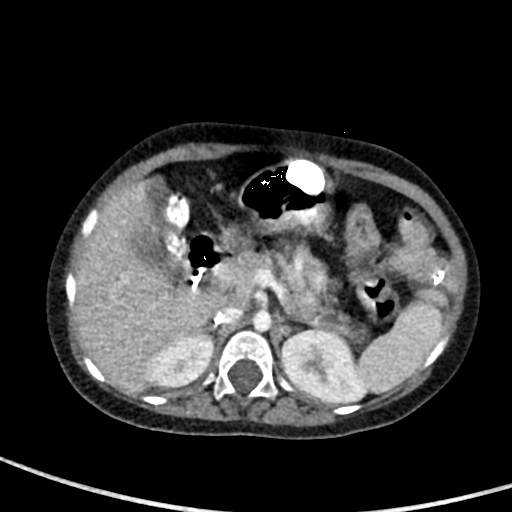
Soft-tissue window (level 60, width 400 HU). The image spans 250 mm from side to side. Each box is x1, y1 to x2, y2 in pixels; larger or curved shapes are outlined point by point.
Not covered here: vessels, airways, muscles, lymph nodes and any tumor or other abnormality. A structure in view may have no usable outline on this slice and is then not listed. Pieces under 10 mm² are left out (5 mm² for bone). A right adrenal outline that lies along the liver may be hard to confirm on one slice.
Transverse CT slice, 3 y, male, with contrast.
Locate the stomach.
Outline [296, 158, 309, 160, 330, 177, 334, 206, 328, 222, 318, 231, 257, 235, 253, 249, 220, 259, 217, 249, 219, 234, 228, 224, 242, 223, 249, 217, 239, 204, 242, 185, 259, 170].
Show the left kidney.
Outline [307, 330, 333, 332, 345, 341, 363, 386, 363, 396, 359, 400, 350, 403, 326, 401, 302, 391, 289, 379, 282, 362, 282, 348, 287, 340].
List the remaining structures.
Liver: outline [154, 176, 157, 178, 154, 209, 159, 232, 156, 234, 147, 228, 134, 229, 130, 235, 134, 256, 170, 284, 183, 285, 195, 293, 213, 290, 219, 297, 220, 307, 203, 328, 178, 334, 156, 349, 142, 370, 147, 390, 133, 392, 110, 382, 82, 347, 76, 319, 77, 275, 89, 234, 106, 203]
Gallbladder: outline [138, 230, 147, 230, 151, 232, 161, 246, 179, 262, 182, 270, 182, 279, 179, 283, 173, 283, 169, 281, 144, 263, 136, 255, 132, 246, 132, 235]
Right kidney: outline [198, 332, 206, 333, 213, 338, 214, 350, 206, 367, 196, 379, 173, 388, 157, 387, 146, 380, 144, 376, 146, 365, 160, 348, 178, 336]
Large intestine: x1=156 y1=174 x2=190 y2=258; outline [355, 202, 366, 203, 373, 214, 382, 239, 378, 255, 379, 264, 399, 297, 397, 315, 388, 324, 379, 325, 369, 318, 347, 277, 345, 219, 348, 209]
Duodenum: x1=184 y1=232 x2=218 y2=291
Pancreas: x1=212 y1=251 x2=272 y2=308; x1=285 y1=294 x2=315 y2=320; x1=315 y1=319 x2=349 y2=335
Spinal canal: x1=228 y1=360 x2=261 y2=393
Small intestine: outline [283, 238, 301, 240, 309, 244, 312, 254, 322, 261, 332, 274, 343, 280, 344, 286, 339, 305, 334, 314, 317, 313, 303, 303, 295, 293, 288, 291, 273, 274, 274, 262, 263, 250, 269, 243]; outline [406, 205, 417, 208, 431, 221, 437, 231, 433, 244, 451, 256, 454, 290, 445, 317, 433, 301, 426, 298, 413, 299, 411, 290, 407, 286, 394, 283, 382, 265, 382, 249, 395, 236, 398, 213]
Spleen: outline [418, 301, 432, 303, 441, 315, 442, 330, 436, 345, 422, 364, 403, 381, 386, 391, 370, 391, 366, 388, 360, 371, 362, 354, 372, 341, 391, 330, 407, 306]
Bones: x1=66 y1=275 x2=75 y2=302; x1=83 y1=211 x2=97 y2=234; x1=85 y1=359 x2=103 y2=380; x1=144 y1=396 x2=165 y2=404; x1=205 y1=374 x2=213 y2=383; outline [241, 332, 255, 333, 266, 342, 272, 360, 271, 378, 276, 390, 275, 394, 269, 396, 250, 395, 264, 375, 254, 359, 241, 357, 237, 359, 227, 371, 227, 378, 234, 390, 231, 393, 224, 393, 218, 398, 214, 395, 214, 386, 220, 374, 219, 364, 224, 349, 230, 340]; x1=281 y1=380 x2=291 y2=389; x1=335 y1=406 x2=358 y2=414; outline [441, 341, 444, 342, 441, 351, 429, 364, 426, 365, 425, 364, 427, 359]
Skin surface: outline [206, 121, 310, 130, 370, 142, 414, 163, 450, 202, 464, 224, 477, 256, 479, 313, 473, 338, 460, 366, 448, 382, 420, 407, 388, 425, 325, 439, 182, 435, 144, 429, 115, 419, 90, 404, 71, 385, 52, 347, 46, 321, 48, 269, 64, 224, 96, 178, 131, 146, 164, 128]